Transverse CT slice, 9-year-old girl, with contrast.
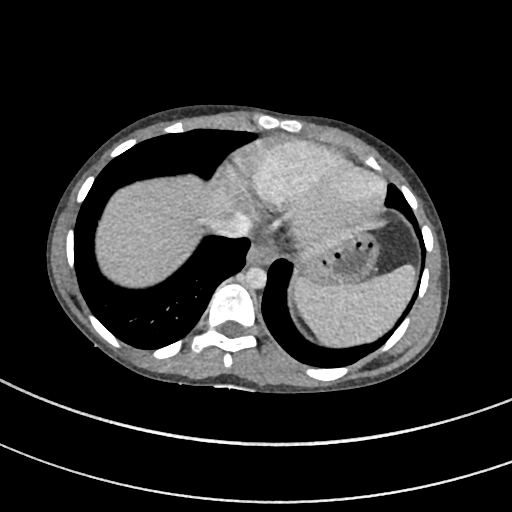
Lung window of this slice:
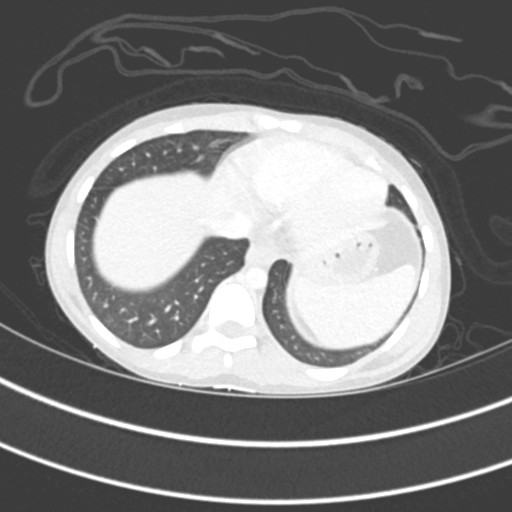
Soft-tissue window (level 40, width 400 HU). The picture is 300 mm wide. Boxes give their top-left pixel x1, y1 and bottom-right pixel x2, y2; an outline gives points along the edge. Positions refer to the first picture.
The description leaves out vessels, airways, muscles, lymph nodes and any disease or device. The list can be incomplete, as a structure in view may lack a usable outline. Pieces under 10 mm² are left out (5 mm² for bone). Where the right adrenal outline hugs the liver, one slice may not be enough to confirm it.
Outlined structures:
Spinal canal at outline [227, 321, 234, 321, 239, 323, 243, 327, 243, 332, 235, 337, 228, 337, 224, 335, 219, 330, 219, 326]. Right lung: outline [191, 130, 246, 132, 250, 139, 225, 153, 208, 177, 194, 171, 181, 171, 143, 177, 116, 187, 95, 219, 95, 266, 112, 286, 137, 292, 159, 286, 171, 278, 209, 236, 247, 239, 249, 246, 245, 262, 238, 271, 216, 285, 203, 312, 182, 337, 151, 349, 135, 347, 117, 337, 92, 312, 82, 294, 74, 262, 76, 221, 94, 181, 115, 158, 145, 140]. The left lung is at outline [280, 259, 291, 265, 291, 273, 285, 288, 287, 312, 295, 329, 305, 340, 315, 346, 330, 350, 355, 348, 378, 341, 379, 345, 352, 363, 338, 367, 320, 367, 304, 363, 293, 357, 276, 340, 262, 314, 262, 298, 268, 281, 268, 271]; outline [390, 185, 393, 185, 402, 194, 413, 213, 415, 219, 415, 226, 401, 211, 395, 207, 390, 207, 387, 205, 386, 198, 388, 195, 388, 187]. The heart is at outline [276, 135, 321, 144, 358, 167, 380, 176, 385, 182, 381, 208, 375, 213, 368, 213, 337, 199, 315, 198, 297, 205, 284, 223, 260, 222, 236, 208, 230, 194, 214, 180, 217, 172, 235, 150]. Esophagus at outline [257, 245, 265, 246, 271, 250, 272, 259, 269, 263, 262, 265, 249, 264, 247, 261, 248, 252, 251, 247]. Liver: outline [176, 175, 194, 175, 219, 187, 229, 196, 229, 206, 206, 224, 183, 261, 161, 279, 146, 285, 116, 281, 102, 269, 97, 253, 98, 229, 107, 205, 127, 186]; outline [322, 200, 344, 204, 379, 220, 381, 224, 373, 227, 363, 227, 316, 249, 305, 249, 300, 246, 292, 233, 291, 221, 293, 214, 302, 204]. The spleen is at outline [404, 265, 415, 268, 413, 291, 397, 318, 371, 340, 346, 346, 329, 345, 309, 327, 296, 305, 294, 286, 298, 277, 324, 285, 355, 285]. The stomach is at outline [360, 232, 371, 235, 378, 245, 375, 263, 364, 278, 354, 282, 323, 282, 304, 275, 301, 262, 308, 254, 329, 247]. Skeleton at x1=66 y1=231 x2=73 y2=265; x1=77 y1=177 x2=93 y2=201; outline [91, 316, 95, 318, 114, 337, 118, 344, 116, 346, 106, 340, 95, 329, 90, 319]; x1=111 y1=140 x2=135 y2=156; x1=154 y1=342 x2=180 y2=358; x1=166 y1=123 x2=182 y2=131; outline [230, 284, 237, 284, 248, 293, 253, 308, 253, 323, 245, 326, 233, 319, 226, 319, 211, 328, 230, 339, 253, 336, 255, 345, 236, 351, 225, 350, 216, 345, 207, 345, 195, 351, 192, 348, 194, 338, 205, 334, 211, 328, 209, 316, 211, 303, 215, 294, 219, 289]; x1=224 y1=354 x2=231 y2=366; outline [262, 116, 267, 116, 276, 120, 295, 121, 299, 123, 301, 126, 294, 131, 290, 131, 281, 127, 268, 128, 263, 126, 259, 122, 259, 119]; outline [334, 368, 345, 368, 346, 372, 333, 380, 320, 380, 310, 376, 307, 373, 309, 369]; x1=366 y1=157 x2=379 y2=169; outline [406, 319, 408, 319, 409, 321, 401, 337, 391, 347, 385, 350, 383, 348, 387, 341]; x1=402 y1=186 x2=417 y2=208; x1=419 y1=269 x2=428 y2=296; x1=422 y1=226 x2=433 y2=250. Outer skin contour: outline [200, 104, 252, 106, 286, 114, 332, 118, 373, 135, 406, 161, 437, 212, 449, 263, 449, 292, 443, 322, 435, 340, 419, 360, 379, 383, 327, 393, 261, 393, 233, 383, 215, 383, 214, 387, 180, 385, 150, 379, 128, 369, 101, 350, 75, 325, 52, 289, 46, 262, 48, 233, 62, 195, 90, 157, 128, 125, 156, 112].